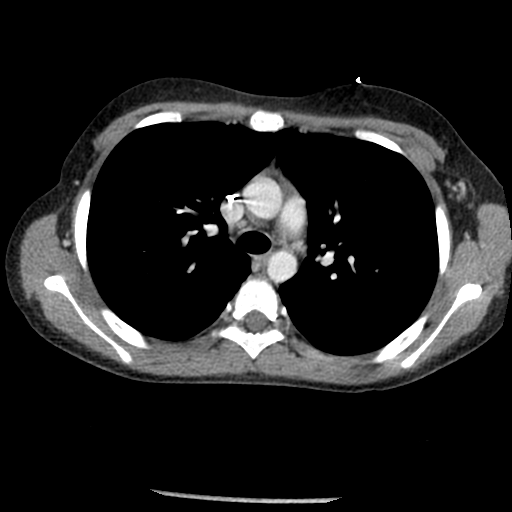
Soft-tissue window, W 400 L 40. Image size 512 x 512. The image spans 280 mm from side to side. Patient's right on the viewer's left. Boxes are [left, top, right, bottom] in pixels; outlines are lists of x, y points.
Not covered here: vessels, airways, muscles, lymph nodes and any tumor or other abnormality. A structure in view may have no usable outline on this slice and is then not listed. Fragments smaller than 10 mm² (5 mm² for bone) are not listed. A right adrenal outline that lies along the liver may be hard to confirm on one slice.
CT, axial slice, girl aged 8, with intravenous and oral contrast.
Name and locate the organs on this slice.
[{"structure": "vertebral canal", "location": ["outline 253,311 260,312 265,316 266,319 265,325 258,331 251,330 246,323 246,317 249,313"]},
{"structure": "right lung", "location": ["outline 192,122 240,126 265,134 277,132 276,154 219,202 219,213 227,227 225,236 234,246 239,240 249,257 248,274 208,325 183,339 164,339 144,333 125,321 100,294 88,261 88,217 94,184 106,159 120,142 139,128 with a hole 184,204 200,211 203,217 194,220 189,214 176,214 171,208 with a hole 208,221 220,227 220,236 205,236 201,223 with a hole 195,227 200,231 182,248 179,238 with a hole 192,261 196,262 196,267 186,274 185,269"], "area": "area 85.1 cm²"},
{"structure": "left lung", "location": ["outline 289,130 305,135 325,134 361,140 396,152 417,171 429,192 437,237 437,273 433,288 417,316 392,339 375,349 341,354 317,347 295,325 280,296 280,287 298,273 309,255 308,202 284,172 277,156 with a hole 334,194 342,214 337,226 327,214 with a hole 339,241 343,243 336,249 336,259 331,266 324,268 313,260 321,243 329,248 with a hole 350,253 356,259 356,276 345,259"], "area": "area 77.7 cm²"},
{"structure": "esophagus", "location": ["[259, 252, 270, 267]"]},
{"structure": "bone", "location": ["outline 54,275 59,275 63,278 71,296 82,313 101,332 128,353 130,357 129,361 124,361 116,349 107,340 85,323 74,305 66,296 61,292 50,290 44,285 45,280 48,277", "outline 86,192 89,195 89,207 85,228 85,259 83,265 79,260 76,250 75,218 80,200", "outline 105,311 112,313 117,318 134,329 139,334 143,346 141,347 133,345 121,338 110,327 105,319 103,315", "outline 170,112 178,113 180,119 160,121 140,127 137,126 139,122 149,116 159,113", "outline 229,327 234,327 240,332 246,334 250,333 253,335 268,333 275,330 282,335 282,338 265,346 254,357 252,357 240,344 227,337 224,337 221,334 221,332", "outline 249,281 264,282 270,286 274,292 277,305 275,311 276,316 274,320 269,319 262,311 256,308 253,308 246,312 240,318 234,317 233,313 235,311 235,303 238,295 242,287", "outline 256,112 276,114 281,118 282,124 276,129 255,129 251,123 251,119", "[357, 132, 400, 151]", "outline 421,319 424,319 421,331 410,344 390,359 385,359 382,361 379,361 377,359 384,349 393,340", "outline 467,283 479,285 481,288 481,293 479,296 470,300 466,300 460,304 450,314 434,338 418,355 412,364 407,367 402,366 401,363 417,350 435,331 451,308 460,288", "outline 439,208 441,209 446,219 449,234 448,260 443,271 440,267 440,252 436,223 436,212"]},
{"structure": "body surface (skin)", "location": ["outline 165,77 195,78 268,95 299,95 361,82 399,90 432,106 492,172 510,211 510,299 495,333 469,354 421,379 391,389 364,392 137,381 86,363 45,340 25,319 8,289 3,260 10,236 25,210 56,181 70,149 97,113 129,88"]}]